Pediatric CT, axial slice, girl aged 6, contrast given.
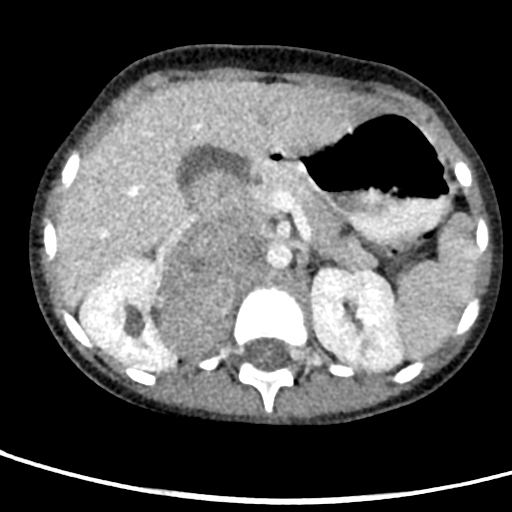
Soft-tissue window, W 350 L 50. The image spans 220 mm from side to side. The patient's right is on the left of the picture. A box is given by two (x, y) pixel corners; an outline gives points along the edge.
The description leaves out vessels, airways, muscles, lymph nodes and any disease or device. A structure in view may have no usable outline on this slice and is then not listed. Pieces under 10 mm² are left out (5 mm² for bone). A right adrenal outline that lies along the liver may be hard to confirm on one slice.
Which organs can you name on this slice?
Spinal canal, liver, gallbladder, spleen, stomach, pancreas, duodenum, large intestine, right kidney and left kidney.
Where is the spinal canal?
At (248, 339)-(288, 370).
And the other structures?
- Liver: outline (200, 82) (297, 85) (363, 96) (394, 107) (374, 111) (304, 149) (271, 146) (259, 158) (215, 141) (186, 146) (171, 167) (171, 179) (187, 205) (186, 213) (150, 248) (107, 268) (70, 310) (59, 291) (58, 223) (84, 160) (102, 137) (141, 103) (165, 90)
- Gallbladder: outline (201, 143) (220, 144) (250, 156) (255, 165) (251, 179) (245, 183) (229, 173) (213, 170) (200, 176) (189, 193) (183, 194) (180, 192) (174, 178) (176, 162) (188, 148)
- Spleen: outline (455, 212) (463, 212) (473, 220) (473, 286) (449, 338) (429, 355) (409, 359) (397, 320) (398, 284) (420, 262) (440, 260) (439, 235)
- Stomach: outline (382, 111) (402, 112) (425, 130) (447, 166) (453, 194) (450, 209) (432, 228) (390, 244) (370, 241) (351, 226) (310, 186) (294, 161) (298, 154)
- Pancreas: outline (272, 167) (293, 168) (333, 211) (339, 222) (341, 234) (353, 236) (361, 247) (377, 260) (376, 265) (372, 268) (351, 269) (335, 259) (324, 257) (312, 243) (310, 229) (296, 199) (283, 187) (272, 185) (268, 181) (265, 170)
- Duodenum: (263, 148)-(293, 166)
- Large intestine: outline (434, 229) (436, 231) (434, 236) (426, 241) (411, 257) (399, 267) (395, 275) (395, 278) (392, 279) (385, 267) (386, 248) (414, 240)
- Right kidney: outline (133, 257) (147, 258) (157, 270) (149, 312) (161, 340) (177, 356) (176, 363) (168, 369) (141, 369) (116, 359) (91, 340) (80, 321) (82, 302) (93, 285) (110, 269)
- Left kidney: outline (324, 267) (350, 273) (370, 271) (387, 281) (404, 347) (402, 358) (394, 366) (382, 371) (356, 367) (321, 344) (313, 325) (311, 289) (317, 272)
- Skeleton: (44, 223)-(56, 258); (62, 154)-(79, 187); (64, 313)-(90, 346); (126, 368)-(154, 384); (200, 358)-(217, 370); outline (271, 288) (285, 292) (297, 304) (301, 311) (302, 324) (306, 333) (304, 342) (300, 345) (292, 345) (280, 338) (262, 335) (241, 344) (238, 343) (234, 331) (238, 313) (244, 300) (258, 289); outline (245, 363) (250, 364) (255, 369) (265, 373) (274, 372) (284, 368) (290, 372) (293, 379) (292, 384) (290, 386) (281, 385) (277, 389) (273, 397) (273, 402) (270, 411) (266, 409) (260, 391) (255, 386) (248, 383) (244, 383) (240, 380) (240, 369); (330, 365)-(352, 376); (395, 363)-(422, 382); (455, 162)-(471, 186); (457, 301)-(477, 333); (477, 220)-(487, 251)
- Outer skin contour: outline (200, 43) (299, 46) (387, 64) (431, 89) (462, 128) (481, 158) (495, 191) (503, 232) (503, 267) (497, 303) (483, 338) (464, 365) (436, 390) (397, 409) (335, 425) (272, 427) (203, 422) (157, 413) (116, 397) (86, 376) (58, 344) (40, 311) (29, 267) (30, 214) (44, 168) (90, 102) (117, 73) (154, 52)